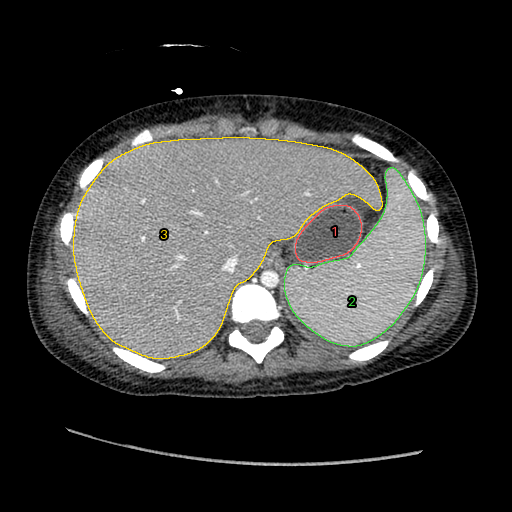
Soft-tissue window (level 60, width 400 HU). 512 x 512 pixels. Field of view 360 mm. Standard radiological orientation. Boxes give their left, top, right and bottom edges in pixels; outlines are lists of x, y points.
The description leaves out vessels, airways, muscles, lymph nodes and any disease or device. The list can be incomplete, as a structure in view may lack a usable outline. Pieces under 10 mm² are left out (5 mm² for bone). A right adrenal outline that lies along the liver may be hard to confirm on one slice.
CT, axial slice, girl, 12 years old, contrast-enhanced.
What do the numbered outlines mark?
1: stomach
2: spleen
3: liver
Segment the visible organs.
The spinal canal is at outline (253, 320) (262, 322) (267, 330) (265, 337) (258, 341) (252, 341) (248, 339) (244, 333) (244, 327) (246, 324). The liver is at outline (222, 137) (295, 141) (341, 152) (373, 177) (382, 206) (375, 210) (349, 193) (323, 206) (304, 222) (294, 236) (273, 241) (268, 246) (258, 268) (234, 288) (219, 329) (205, 345) (193, 352) (169, 358) (141, 355) (112, 341) (96, 323) (84, 298) (73, 255) (74, 226) (80, 202) (101, 170) (125, 152) (153, 142). Spleen at outline (390, 167) (395, 168) (405, 180) (421, 212) (425, 234) (421, 278) (407, 306) (384, 332) (361, 345) (336, 344) (312, 331) (292, 311) (284, 291) (285, 273) (292, 264) (311, 267) (346, 258) (352, 253) (384, 211) (387, 196) (384, 176). Stomach: outline (333, 205) (350, 206) (358, 214) (361, 222) (361, 232) (357, 243) (343, 255) (317, 262) (299, 260) (295, 253) (295, 243) (299, 234) (321, 210). Skeleton: outline (68, 213) (74, 214) (74, 224) (72, 229) (72, 236) (66, 243) (61, 238) (59, 228) (61, 219) (65, 214); outline (70, 279) (74, 279) (79, 286) (85, 302) (87, 313) (83, 312) (73, 300) (67, 284) (68, 280); outline (100, 159) (102, 161) (102, 166) (100, 170) (90, 182) (84, 187) (82, 187) (79, 181) (84, 170) (90, 164); outline (114, 348) (128, 350) (132, 353) (140, 355) (164, 367) (162, 370) (158, 372) (147, 372) (141, 370) (124, 361) (114, 351); left=133, top=130, right=151, bottom=145; outline (275, 327) (278, 327) (282, 331) (283, 339) (280, 343) (273, 347) (259, 363) (248, 353) (240, 348) (231, 345) (229, 342) (229, 335) (234, 330) (237, 330) (250, 343) (264, 344) (267, 340) (267, 337); outline (253, 283) (265, 288) (271, 294) (279, 314) (277, 317) (269, 320) (254, 318) (247, 322) (236, 321) (232, 317) (232, 302) (234, 294) (241, 286); outline (379, 341) (386, 341) (387, 344) (375, 356) (367, 360) (353, 360) (350, 357) (352, 353) (360, 348) (377, 343); outline (356, 135) (382, 146) (396, 160) (390, 161) (381, 158) (367, 149) (361, 147) (353, 140) (353, 138); outline (410, 172) (413, 173) (424, 185) (428, 196) (427, 199) (423, 199) (417, 196) (411, 188) (407, 180); outline (432, 269) (432, 283) (424, 298) (418, 304) (416, 304) (416, 295) (421, 281) (423, 277); outline (432, 214) (438, 222) (437, 238) (439, 240) (437, 242) (433, 242) (428, 237) (426, 229) (426, 222). Outer skin contour at outline (218, 94) (292, 96) (346, 106) (392, 124) (433, 155) (461, 204) (477, 273) (473, 316) (453, 346) (429, 361) (364, 383) (312, 395) (269, 397) (123, 393) (84, 377) (48, 351) (38, 338) (30, 318) (26, 269) (34, 220) (52, 178) (83, 140) (112, 120) (176, 96).